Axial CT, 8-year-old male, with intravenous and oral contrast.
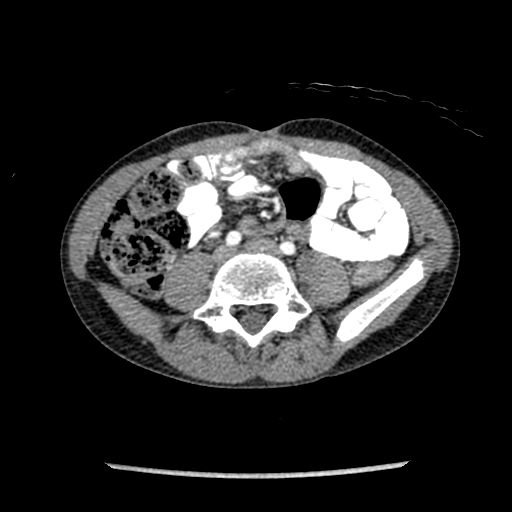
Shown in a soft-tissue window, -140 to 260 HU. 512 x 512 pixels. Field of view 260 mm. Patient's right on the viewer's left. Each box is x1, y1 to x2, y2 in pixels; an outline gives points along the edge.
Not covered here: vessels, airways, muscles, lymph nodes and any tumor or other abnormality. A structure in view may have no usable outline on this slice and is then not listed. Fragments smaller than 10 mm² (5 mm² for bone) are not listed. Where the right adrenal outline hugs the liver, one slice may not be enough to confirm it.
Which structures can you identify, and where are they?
| Structure | Location |
|---|---|
| Large intestine | outline [152, 170, 171, 172, 184, 179, 176, 211, 188, 233, 186, 251, 172, 263, 155, 298, 144, 297, 127, 288, 106, 265, 99, 251, 99, 230, 108, 212, 125, 190]; x1=276 y1=175 x2=322 y2=222; x1=355 y1=261 x2=391 y2=286; 26.7 cm² |
| Small intestine | outline [266, 139, 281, 140, 377, 171, 407, 224, 408, 235, 403, 251, 382, 258, 352, 258, 300, 242, 296, 230, 317, 214, 326, 193, 326, 180, 313, 169, 279, 175, 273, 183, 271, 204, 267, 208, 258, 207, 253, 194, 227, 201, 217, 224, 191, 247, 191, 228, 179, 211, 187, 193, 188, 177, 167, 167, 166, 160]; 39.7 cm² |
| Bones | outline [258, 253, 279, 261, 311, 310, 295, 323, 291, 331, 272, 329, 251, 346, 235, 330, 227, 328, 216, 332, 205, 321, 193, 316, 209, 298, 214, 279, 228, 260, 239, 254] with a hole [234, 303, 274, 303, 278, 310, 258, 333, 251, 335, 229, 313, 229, 307]; outline [414, 259, 421, 262, 422, 278, 384, 308, 357, 335, 345, 341, 341, 340, 337, 332, 344, 318, 352, 310, 396, 280, 409, 267] |
| Skin surface | outline [301, 118, 334, 120, 381, 144, 420, 175, 449, 210, 459, 237, 459, 262, 449, 295, 433, 321, 404, 346, 363, 367, 304, 385, 264, 389, 209, 387, 173, 379, 131, 363, 94, 337, 68, 296, 62, 276, 60, 249, 72, 210, 97, 177, 134, 148, 181, 126, 227, 121, 267, 128] |